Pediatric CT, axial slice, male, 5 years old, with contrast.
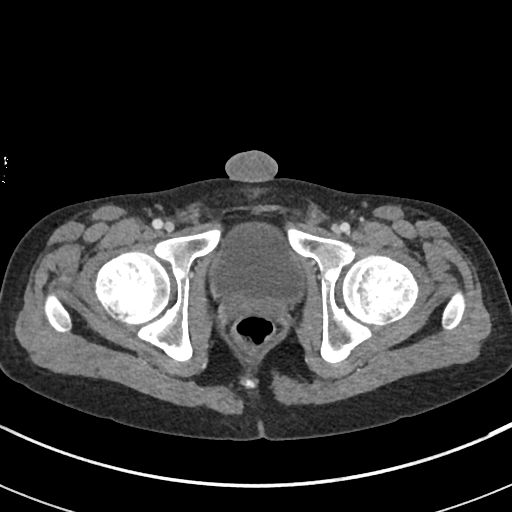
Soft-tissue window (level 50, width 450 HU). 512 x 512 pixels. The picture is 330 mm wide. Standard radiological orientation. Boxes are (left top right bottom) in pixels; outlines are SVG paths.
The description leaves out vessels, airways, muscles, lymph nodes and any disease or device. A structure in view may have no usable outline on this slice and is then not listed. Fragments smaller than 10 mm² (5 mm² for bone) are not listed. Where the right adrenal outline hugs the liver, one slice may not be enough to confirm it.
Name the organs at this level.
Upper right femur, bladder, prostate gland, rectum and upper left femur.
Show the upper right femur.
At (45 294 70 331); outline M130 252H140L154 259L164 269L169 283L168 298L164 307L152 318L139 323L122 321L113 316L103 307L95 291L99 271L112 259Z.
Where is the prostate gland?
At (226 302 279 317).
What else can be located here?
- Bladder: outline M245 222L270 224L283 234L303 272L304 288L299 298L289 303H265L226 300L213 293L209 279L212 263L230 229Z
- Rectum: (230 315 275 354)
- Upper left femur: outline M369 256H384L394 260L411 273L417 284L418 293L412 306L402 316L388 323H370L358 318L349 310L344 300L343 285L348 272L354 264Z; (442 292 463 328)
- Remaining bones: outline M210 230L219 231L216 245L211 251L191 261L187 275V327L192 353L186 360H175L162 348L138 335L144 326L161 318L178 299L177 282L172 264L167 259L159 257L154 249L160 242Z; outline M290 229L337 240L350 246L354 252L352 260L344 264L339 271L334 284V301L349 318L365 326L371 334L338 362H329L320 353L323 335L322 279L324 274L312 257L303 256L292 247L288 236Z
- Body surface (skin): outline M250 151L266 154L280 173L288 178L356 194H380L430 202L463 219L486 245L510 293V371L460 399L378 429L290 443L263 439L195 441L146 433L52 401L1 372V275L18 243L36 223L71 204L108 196L166 190L214 178L223 172L234 156Z